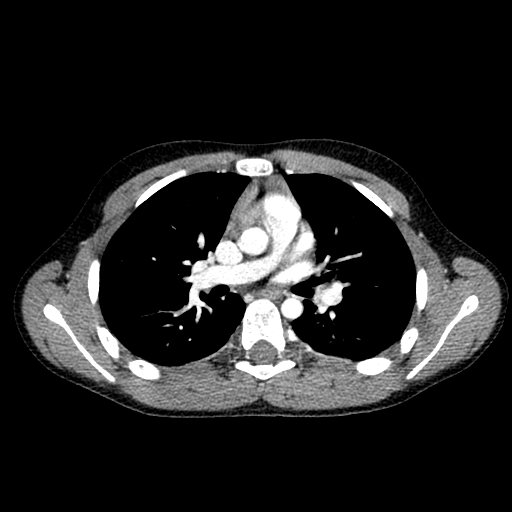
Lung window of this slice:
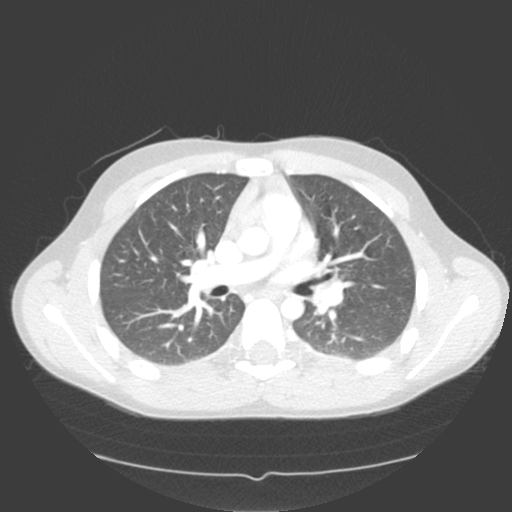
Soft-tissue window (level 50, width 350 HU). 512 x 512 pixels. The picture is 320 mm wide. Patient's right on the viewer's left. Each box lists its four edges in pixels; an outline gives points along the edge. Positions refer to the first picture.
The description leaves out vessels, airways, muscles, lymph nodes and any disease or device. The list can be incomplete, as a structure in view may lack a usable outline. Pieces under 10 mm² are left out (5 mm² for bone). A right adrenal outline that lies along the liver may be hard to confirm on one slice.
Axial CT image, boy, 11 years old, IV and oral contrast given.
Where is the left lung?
Outline (294, 174) (319, 174) (346, 184) (390, 220) (407, 247) (415, 275) (409, 318) (391, 343) (372, 354) (356, 358) (333, 350) (323, 351) (303, 339) (294, 329) (293, 323) (303, 314) (307, 301) (314, 306) (315, 316) (325, 315) (332, 328) (336, 329) (335, 308) (344, 299) (344, 289) (353, 283) (338, 276) (336, 264) (365, 256) (360, 250) (334, 259) (327, 253) (319, 259) (319, 241) (314, 226) (288, 180); outline (329, 272) (333, 273) (330, 278) (310, 286) (312, 290) (312, 293) (310, 295) (301, 295) (294, 291) (294, 287) (298, 284) (310, 280) (312, 278) (319, 278).
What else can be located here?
Right lung: outline (207, 172) (236, 174) (246, 177) (247, 182) (231, 206) (215, 246) (205, 250) (206, 237) (200, 228) (195, 237) (200, 257) (180, 261) (189, 268) (187, 275) (176, 274) (189, 285) (187, 301) (177, 309) (158, 308) (139, 317) (163, 313) (170, 314) (173, 319) (193, 308) (193, 325) (196, 326) (204, 309) (210, 316) (214, 313) (202, 296) (208, 298) (217, 286) (227, 288) (226, 293) (218, 296) (222, 301) (229, 294) (236, 294) (244, 309) (238, 323) (214, 351) (180, 363) (160, 363) (135, 353) (108, 324) (100, 299) (102, 260) (115, 234) (149, 198) (177, 180) with a hole (168, 322) (176, 325) (172, 328) (159, 327)
Heart: outline (267, 194) (282, 194) (301, 211) (315, 240) (315, 267) (308, 278) (295, 284) (228, 285) (216, 271) (214, 250) (242, 216)
Thymus: outline (273, 174) (278, 174) (282, 177) (288, 185) (292, 193) (293, 199) (280, 191) (267, 191) (262, 193) (255, 198) (226, 232) (234, 206) (250, 182) (255, 178) (261, 178)
Spinal canal: outline (263, 341) (267, 342) (272, 346) (275, 351) (275, 357) (272, 361) (268, 363) (256, 363) (251, 359) (250, 353) (252, 348) (256, 344)
Esophagus: left=251, top=288, right=276, bottom=300
Bones: outline (47, 304) (52, 305) (59, 311) (77, 341) (92, 357) (94, 361) (114, 378) (112, 381) (109, 380) (86, 358) (75, 344) (71, 336) (62, 326) (52, 321) (45, 315) (44, 307); outline (94, 261) (98, 263) (98, 288) (97, 296) (93, 303) (90, 299) (88, 291) (88, 274) (90, 267); outline (97, 327) (106, 329) (116, 340) (118, 347) (117, 357) (113, 357) (110, 355) (103, 346) (98, 335); outline (135, 360) (143, 360) (151, 364) (158, 371) (158, 376) (156, 378) (147, 379) (136, 375) (129, 367) (130, 362); outline (182, 170) (185, 172) (183, 175) (176, 177) (168, 182) (136, 205) (136, 202) (139, 197) (148, 188) (165, 177); outline (287, 360) (293, 362) (294, 365) (289, 369) (282, 370) (265, 379) (256, 377) (236, 367) (236, 364) (238, 362) (247, 362) (251, 366) (275, 366) (280, 362); outline (245, 159) (266, 160) (271, 165) (271, 171) (264, 175) (249, 175) (241, 173) (237, 168) (237, 163) (240, 160); outline (263, 299) (272, 303) (279, 314) (283, 331) (282, 335) (285, 342) (283, 349) (279, 352) (278, 349) (266, 339) (258, 339) (248, 349) (242, 345) (243, 320) (247, 308) (252, 302); left=288, top=330, right=295, bottom=339; outline (354, 183) (361, 184) (373, 192) (389, 207) (392, 213) (391, 215) (386, 213) (363, 194) (354, 185); outline (377, 357) (389, 360) (390, 363) (384, 370) (379, 373) (371, 375) (364, 374) (357, 369) (357, 365) (360, 362); outline (412, 328) (414, 328) (417, 331) (417, 337) (410, 349) (407, 352) (402, 352) (402, 336); outline (471, 295) (474, 295) (477, 298) (478, 304) (476, 308) (454, 324) (438, 350) (413, 376) (409, 378) (407, 376) (408, 374) (434, 349) (446, 327) (458, 314) (465, 300); outline (421, 269) (425, 272) (427, 278) (427, 295) (424, 306) (422, 308) (419, 308) (416, 293) (416, 280) (418, 272)
Skin surface: outline (296, 138) (344, 140) (391, 159) (414, 180) (441, 222) (499, 271) (509, 288) (503, 318) (491, 343) (469, 366) (397, 405) (365, 413) (336, 417) (160, 417) (128, 409) (63, 379) (30, 351) (14, 318) (14, 294) (18, 282) (29, 266) (65, 231) (96, 183) (113, 165) (137, 150) (168, 141) (201, 139) (260, 144)